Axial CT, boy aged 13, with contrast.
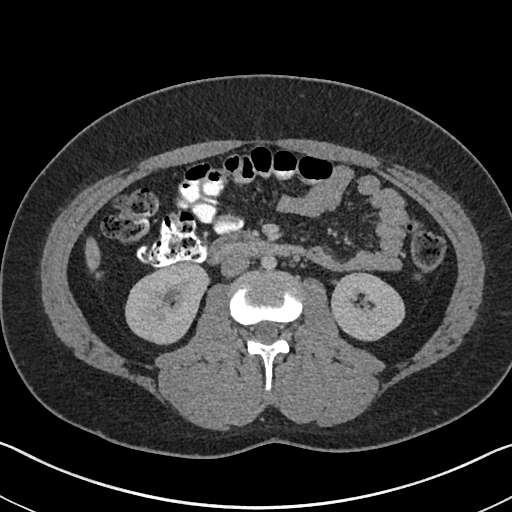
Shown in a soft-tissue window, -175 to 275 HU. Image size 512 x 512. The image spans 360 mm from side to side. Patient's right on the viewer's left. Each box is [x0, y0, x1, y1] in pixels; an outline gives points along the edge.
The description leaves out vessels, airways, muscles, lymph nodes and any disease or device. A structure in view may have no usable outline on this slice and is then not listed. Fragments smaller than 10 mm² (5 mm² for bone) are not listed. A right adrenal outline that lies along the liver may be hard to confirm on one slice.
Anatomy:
- Spinal canal: [256, 322, 277, 344]
- Liver: [84, 235, 104, 281]
- Duodenum: outline 243,231 250,233 264,242 301,246 304,248 305,252 294,253 287,256 263,254 258,257 250,257 240,251 232,250 228,252 217,265 211,265 207,262 208,251 215,240 228,234
- Small intestine: outline 254,145 273,151 289,150 297,157 327,158 334,165 352,168 353,176 339,205 332,211 313,217 278,212 276,206 283,194 302,197 312,186 296,176 281,182 275,175 259,174 248,185 230,180 217,201 220,211 229,209 243,218 241,229 217,235 211,224 200,222 189,209 175,206 176,190 187,168 200,162 218,168 229,154 246,154; outline 367,174 377,177 381,188 394,189 404,200 407,213 405,236 398,254 403,269 399,272 372,270 340,272 316,264 306,256 306,253 311,246 317,244 326,245 340,257 346,257 359,249 375,253 380,248 381,239 376,233 380,220 379,210 373,207 370,198 361,194 357,188 358,179
- Large intestine: [99, 186, 159, 245]; outline 171,210 187,210 192,213 195,218 195,233 207,241 205,259 202,262 180,260 161,267 141,263 136,257 136,251 139,247 150,244 156,239 163,216; [406, 218, 446, 283]
- Right kidney: outline 182,262 198,264 209,275 209,283 189,327 178,340 165,345 139,337 125,319 125,305 131,288 148,274
- Left kidney: outline 355,272 364,272 380,278 399,294 405,305 405,316 402,321 392,331 371,342 348,335 339,326 331,311 332,294 337,283 344,276
- Skeleton: outline 242,289 245,290 245,300 251,306 279,308 284,303 284,296 289,294 301,304 301,311 294,319 290,321 273,321 269,319 262,319 254,323 241,323 232,316 230,312 230,301 233,296; outline 279,340 284,340 289,348 287,351 278,352 274,356 271,363 271,384 269,388 267,388 266,367 264,360 259,354 249,352 248,343 250,341 254,341 268,346
- Outer skin contour: outline 242,74 319,78 382,94 438,124 488,172 511,209 511,369 476,407 437,429 375,449 334,452 268,443 224,457 188,459 124,447 80,429 48,410 28,389 1,338 0,262 16,212 33,181 75,135 118,106 175,84